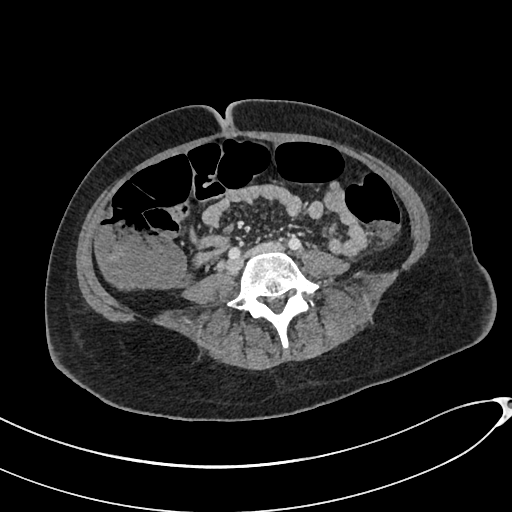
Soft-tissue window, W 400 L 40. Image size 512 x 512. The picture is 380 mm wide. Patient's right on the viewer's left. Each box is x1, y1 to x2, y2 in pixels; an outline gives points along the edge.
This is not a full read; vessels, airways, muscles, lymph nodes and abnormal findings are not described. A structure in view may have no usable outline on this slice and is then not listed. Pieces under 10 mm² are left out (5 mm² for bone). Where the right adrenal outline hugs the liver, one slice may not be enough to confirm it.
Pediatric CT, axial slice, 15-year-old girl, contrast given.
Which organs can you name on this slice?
Large bowel and small bowel.
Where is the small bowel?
Outline [212, 141, 219, 142, 221, 151, 215, 167, 215, 179, 227, 190, 241, 190, 265, 183, 278, 184, 298, 196, 306, 207, 315, 200, 321, 201, 329, 185, 338, 182, 343, 189, 343, 204, 364, 231, 367, 247, 353, 256, 336, 255, 329, 250, 321, 227, 329, 222, 336, 223, 337, 239, 347, 241, 350, 238, 346, 233, 349, 227, 340, 221, 337, 213, 325, 208, 317, 219, 304, 212, 291, 217, 278, 201, 263, 197, 250, 202, 231, 203, 215, 228, 205, 225, 201, 215, 219, 198, 194, 203, 187, 217, 181, 221, 176, 238, 153, 228, 143, 213, 157, 208, 174, 208, 190, 200, 194, 170, 186, 150]; outline [231, 222, 234, 224, 234, 227, 229, 235, 230, 245, 228, 248, 217, 258, 201, 267, 194, 269, 191, 265, 191, 261, 196, 252, 196, 248, 189, 239, 189, 226, 191, 225, 193, 227, 196, 237, 198, 239, 202, 239, 209, 235, 219, 234, 222, 231, 222, 229].
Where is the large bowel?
Outline [181, 151, 186, 153, 193, 170, 189, 199, 173, 207, 146, 209, 142, 214, 154, 230, 181, 248, 186, 257, 185, 275, 172, 289, 128, 292, 115, 289, 103, 278, 94, 257, 93, 235, 100, 215, 117, 187, 132, 173]; outline [229, 137, 274, 143, 304, 140, 336, 146, 345, 157, 346, 169, 339, 178, 331, 182, 298, 184, 281, 179, 272, 163, 245, 187, 228, 189, 217, 179, 216, 171, 222, 155, 220, 141]; outline [369, 170, 378, 173, 386, 180, 399, 203, 402, 214, 401, 227, 393, 235, 384, 236, 370, 230, 352, 215, 344, 203, 346, 185, 350, 182, 359, 182].
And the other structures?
Bone: outline [272, 252, 286, 255, 307, 280, 318, 286, 312, 292, 305, 290, 301, 292, 307, 308, 289, 320, 286, 327, 287, 347, 282, 345, 277, 329, 267, 318, 264, 316, 255, 318, 247, 309, 232, 307, 228, 304, 240, 293, 242, 276, 248, 262, 255, 256] with a hole [294, 287, 297, 290, 296, 294, 287, 301, 280, 314, 275, 314, 256, 299, 259, 295, 280, 295]
Body surface (skin): outline [249, 99, 303, 102, 336, 112, 386, 138, 430, 172, 463, 214, 475, 255, 491, 280, 496, 299, 491, 327, 473, 345, 416, 371, 331, 403, 282, 417, 251, 421, 181, 421, 113, 407, 65, 375, 53, 361, 48, 348, 44, 296, 50, 254, 60, 222, 90, 169, 133, 129, 177, 108, 199, 105, 223, 110, 235, 102]